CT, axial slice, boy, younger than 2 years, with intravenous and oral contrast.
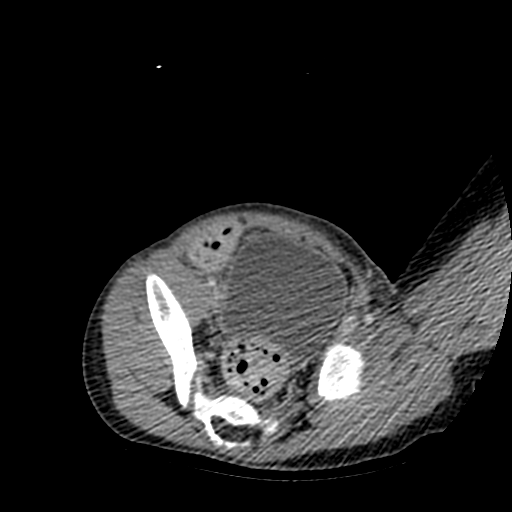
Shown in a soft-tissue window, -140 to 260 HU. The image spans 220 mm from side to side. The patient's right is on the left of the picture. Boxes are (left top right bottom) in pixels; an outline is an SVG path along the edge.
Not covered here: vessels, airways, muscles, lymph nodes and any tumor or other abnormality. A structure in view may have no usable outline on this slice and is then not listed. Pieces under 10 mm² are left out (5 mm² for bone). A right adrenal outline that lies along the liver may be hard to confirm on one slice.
On this slice:
Large intestine: outline M225 218H235L241 223L244 227L243 235L230 263L225 269L212 274L204 273L195 268L188 259V246L193 236L201 228Z
Urinary bladder: outline M257 231L280 234L321 251L339 267L347 283L345 305L335 328L322 348L301 369L294 366L285 347L271 335L258 330L234 331L222 327V300L232 262L244 239Z
Rectum: outline M249 333H259L277 342L284 350L290 365L288 378L281 390L272 398L259 404L230 390L224 380L221 367L222 343Z
Bones: outline M153 274L161 279L170 290L184 313L191 331L192 347L197 363L189 381L188 400L185 406L178 398L171 357L153 324L150 314L146 280L148 276Z; outline M198 392L209 400H214L222 396L226 398L236 397L244 400L245 403L255 411L259 421L253 424H234L220 415H211L209 417V423L213 432L222 441V443L218 444L211 439L205 428L206 425L194 413L196 411L194 401L195 394Z; outline M338 344L348 346L358 352L363 363L358 374V391L351 393L344 398L341 397L329 400L318 393L319 375L327 356V352Z
Skin surface: outline M487 161L492 163L497 175L509 223V289L499 332L487 364L468 397L441 429L423 435L393 453L360 461H338L313 469H260L137 441L116 430L99 411L84 373L86 331L105 286L135 254L214 210L249 203L271 204L320 218L340 228L390 281L397 282L406 276V268L413 255Z